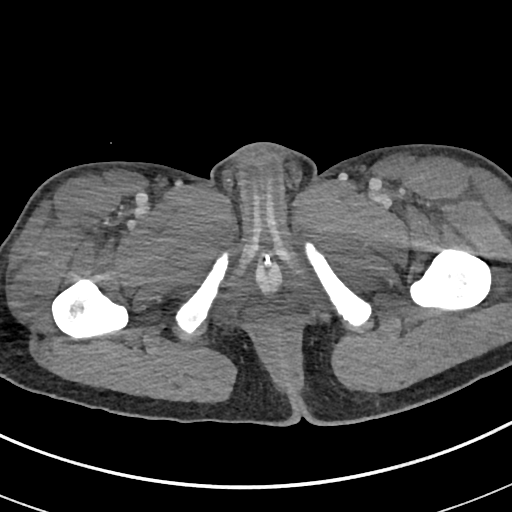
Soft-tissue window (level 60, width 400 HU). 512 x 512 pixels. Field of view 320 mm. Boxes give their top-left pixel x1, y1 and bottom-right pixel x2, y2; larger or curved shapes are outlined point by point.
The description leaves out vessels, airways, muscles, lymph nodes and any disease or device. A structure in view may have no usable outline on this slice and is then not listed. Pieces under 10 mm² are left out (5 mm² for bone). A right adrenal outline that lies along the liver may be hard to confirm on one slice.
Axial CT image, male aged 16, contrast given.
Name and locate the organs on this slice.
| Label | Position |
|---|---|
| Right proximal femur | outline [82, 280, 91, 282, 110, 302, 124, 308, 127, 320, 122, 327, 89, 336, 72, 336, 57, 325, 52, 310, 53, 302, 60, 294] |
| Left proximal femur | outline [445, 251, 467, 254, 487, 266, 490, 277, 489, 287, 481, 301, 470, 306, 450, 308, 421, 305, 412, 296, 410, 291, 412, 286, 424, 276, 436, 256] |
| Other bones | outline [224, 254, 227, 255, 227, 265, 223, 277, 217, 286, 216, 293, 209, 305, 205, 317, 198, 326, 189, 333, 179, 325, 176, 316, 183, 305, 202, 285, 213, 269, 217, 260]; outline [308, 243, 323, 256, 336, 277, 351, 292, 369, 305, 371, 309, 370, 314, 363, 323, 356, 326, 353, 325, 344, 319, 338, 312, 308, 257, 306, 251, 306, 245] |
| Skin surface | outline [258, 142, 285, 146, 321, 167, 386, 146, 442, 144, 475, 152, 509, 172, 510, 369, 422, 407, 374, 421, 341, 426, 305, 422, 286, 426, 217, 421, 184, 423, 127, 417, 32, 393, 1, 380, 0, 243, 27, 201, 47, 179, 73, 166, 115, 160, 149, 162, 192, 174, 205, 174, 236, 150] |